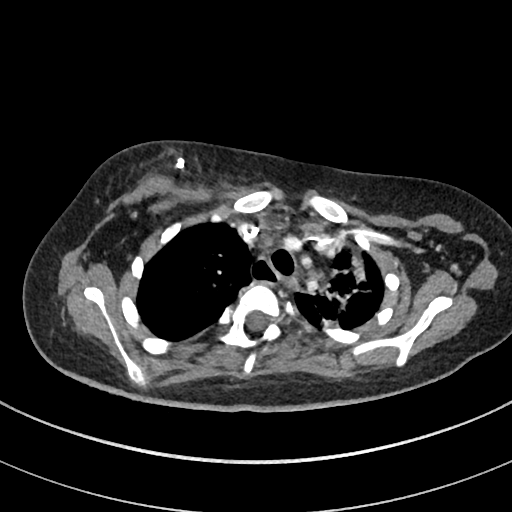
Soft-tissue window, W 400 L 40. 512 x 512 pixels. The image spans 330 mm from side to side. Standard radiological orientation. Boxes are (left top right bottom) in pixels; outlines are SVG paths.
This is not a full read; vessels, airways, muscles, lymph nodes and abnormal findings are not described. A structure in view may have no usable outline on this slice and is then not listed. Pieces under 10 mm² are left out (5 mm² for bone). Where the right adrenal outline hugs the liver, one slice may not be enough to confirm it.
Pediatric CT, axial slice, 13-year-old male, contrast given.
Structures:
[{"structure": "spinal canal", "location": ["outline M253 313H261L266 318L265 327L259 331H253L248 327L247 319Z"]},
{"structure": "right lung", "location": ["outline M201 224H225L233 229L247 247L251 264L261 265V275L259 278L252 275L210 324L187 337L166 339L151 330L138 310V290L144 268L181 232Z"]},
{"structure": "left lung", "location": ["outline M344 250L351 254L356 263L366 254L377 266L384 288L379 307L368 320L350 329L343 328L336 320L325 318L314 324L300 312L295 296L302 293L329 299L337 298L331 287V281L336 274L332 264L336 256Z"]},
{"structure": "esophagus", "location": ["outline M258 258L265 259L277 273L279 276V281L276 284H268L253 279L251 275V266L253 262Z"]},
{"structure": "bones", "location": ["outline M88 287H95L102 293L105 313L114 329L117 340L128 358L139 368L143 378L142 381H137L131 377L128 371L126 361L116 343L108 320L100 307L93 300L88 299L84 294V290Z", "outline M126 297L131 300L137 312V321L135 326H133L126 320L122 310V301Z", "(132 257 143 277)", "outline M147 338H158L165 341L167 343L165 350L161 353H152L148 351L143 345L144 341Z", "(161 224 180 242)", "(220 308 230 323)", "outline M255 286H263L274 295L277 301L278 314L272 315L260 309L250 310L244 316L242 328L246 337L255 343L246 347L236 344H228L222 338L230 332V329L234 324L232 316L240 304V299L242 296Z", "outline M255 192H267L271 196L264 207L254 212H242L234 208V204L240 198Z", "(244 355 254 372)", "(264 324 279 339)", "(286 302 292 312)", "outline M314 197L324 198L336 203L345 212L347 220L345 222H334L324 217L311 203V200Z", "outline M338 328L341 330L357 334V339L350 343L341 342L334 339L326 331L328 329Z", "outline M441 296L449 298L452 302L451 304L445 309L439 311L432 318L426 328L416 336L405 358V361L402 364L399 365L397 363L400 349L397 346L393 345L378 346L357 354L354 353L355 348L362 344L376 340L395 338L408 332L416 325L430 303L435 298Z", "(356 238 369 249)", "(377 307 392 324)", "(385 274 399 290)"]},
{"structure": "skin surface", "location": ["outline M155 140L210 142L345 170L425 178L468 192L511 226L510 337L453 374L424 387L367 403L287 413H222L139 403L93 389L63 375L43 358L28 332L22 305L26 270L39 243L91 175L118 152Z"]}]